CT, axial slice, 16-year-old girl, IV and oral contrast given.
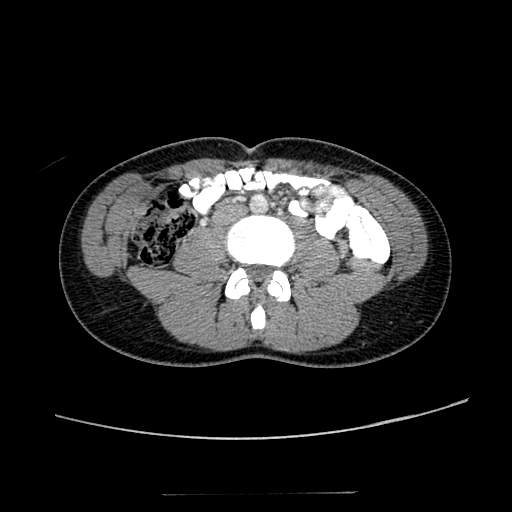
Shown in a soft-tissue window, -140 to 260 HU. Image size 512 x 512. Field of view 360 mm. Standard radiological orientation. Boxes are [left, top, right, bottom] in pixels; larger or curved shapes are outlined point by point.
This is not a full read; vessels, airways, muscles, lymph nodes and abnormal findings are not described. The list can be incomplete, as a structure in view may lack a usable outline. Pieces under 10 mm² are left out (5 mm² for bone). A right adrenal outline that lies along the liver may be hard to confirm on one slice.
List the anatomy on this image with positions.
| Organ or tissue | Where |
|---|---|
| Small intestine | outline 254,166 326,179 344,186 380,225 390,246 389,257 380,261 352,253 343,254 335,241 316,230 311,217 299,217 290,212 285,195 279,191 245,191 241,197 225,198 213,208 207,224 201,225 199,210 192,199 178,188 182,180 189,175 207,176 224,169 |
| Large intestine | outline 170,190 176,190 190,201 198,214 198,222 181,242 165,267 148,267 137,256 137,248 131,237 132,228 148,203 154,197; [348, 258, 381, 273] |
| Bones | [225, 268, 250, 299]; outline 252,215 278,218 292,233 294,249 288,260 281,265 246,264 237,260 229,252 228,234 230,230 239,221; [250, 306, 265, 329]; [267, 270, 290, 301] |
| Skin surface | outline 206,136 228,138 248,145 283,137 322,140 362,154 414,184 438,212 451,253 447,297 430,329 397,353 350,367 309,367 261,358 202,367 177,367 129,357 94,338 72,312 60,280 58,250 70,208 95,178 113,166 166,144 |